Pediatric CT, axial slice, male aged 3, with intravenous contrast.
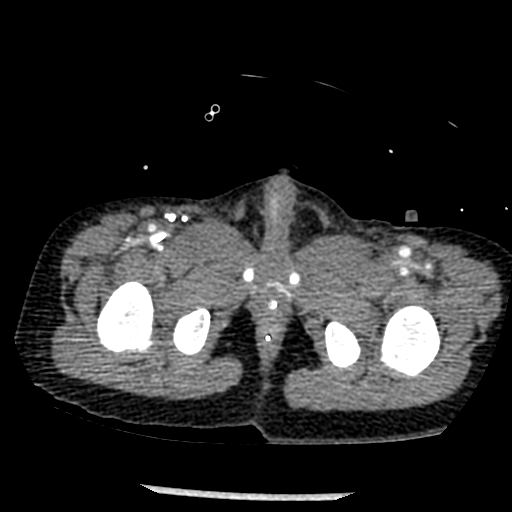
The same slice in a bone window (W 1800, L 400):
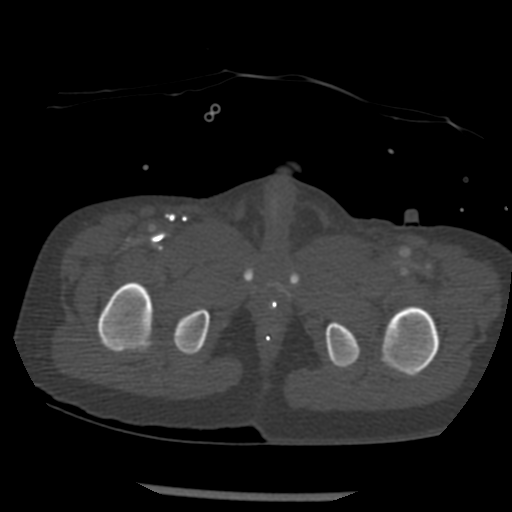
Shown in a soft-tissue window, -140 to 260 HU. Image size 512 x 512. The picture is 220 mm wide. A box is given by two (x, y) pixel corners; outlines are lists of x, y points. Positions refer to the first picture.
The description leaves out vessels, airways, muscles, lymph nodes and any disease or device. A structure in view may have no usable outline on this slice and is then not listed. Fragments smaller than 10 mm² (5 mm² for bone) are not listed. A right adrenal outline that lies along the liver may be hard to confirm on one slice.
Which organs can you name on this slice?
Rectum, prostate, right proximal femur and left proximal femur.
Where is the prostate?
At (262, 295)-(282, 315).
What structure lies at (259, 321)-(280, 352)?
Rectum.
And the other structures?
Right proximal femur: outline (129, 282) (141, 284) (147, 290) (151, 299) (151, 343) (142, 350) (131, 348) (115, 351) (107, 347) (101, 340) (97, 329) (98, 318) (113, 293)
Left proximal femur: outline (408, 307) (418, 307) (428, 312) (435, 324) (439, 342) (437, 352) (431, 361) (413, 375) (392, 367) (381, 359) (382, 344) (388, 322) (396, 312)
Other bones: (173, 308)-(209, 354); (243, 268)-(253, 281); (290, 272)-(300, 284); (325, 321)-(360, 367)
Skin surface: outline (280, 172) (296, 176) (354, 215) (458, 228) (510, 249) (510, 303) (495, 344) (472, 391) (445, 426) (431, 435) (401, 441) (280, 444) (242, 428) (184, 429) (133, 425) (106, 419) (60, 401) (34, 380) (18, 347) (17, 324) (39, 254) (62, 221) (83, 208) (111, 200) (138, 196) (205, 197)